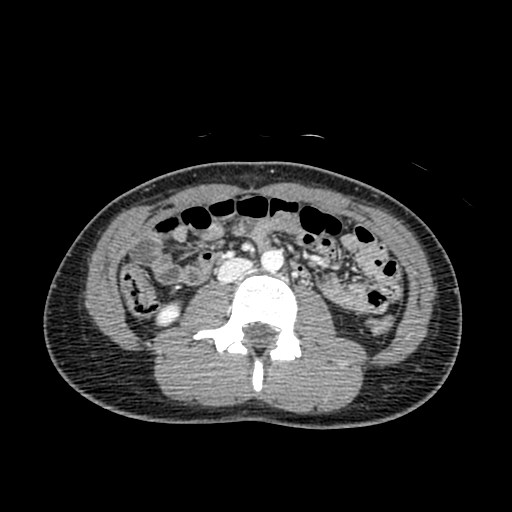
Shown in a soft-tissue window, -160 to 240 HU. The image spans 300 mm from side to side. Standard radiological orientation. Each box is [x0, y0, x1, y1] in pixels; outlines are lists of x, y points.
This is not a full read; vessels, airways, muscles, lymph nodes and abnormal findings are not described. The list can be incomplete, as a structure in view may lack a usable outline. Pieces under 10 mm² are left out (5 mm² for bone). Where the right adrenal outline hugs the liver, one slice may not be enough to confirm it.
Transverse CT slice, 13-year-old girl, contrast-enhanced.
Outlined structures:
| Structure | Location |
|---|---|
| Large intestine | [119, 261, 162, 321]; [365, 314, 395, 335]; 7.8 cm² |
| Small intestine | outline 248,195 298,200 367,226 401,263 404,281 400,300 381,314 352,311 331,302 320,291 314,270 333,272 340,284 365,282 368,278 341,243 343,256 334,262 325,255 300,246 293,233 273,229 269,232 272,248 260,253 251,238 231,232 231,226 238,221 237,214 221,221 225,232 218,239 204,240 188,229 184,241 172,236 163,243 162,250 169,253 177,264 193,262 200,250 214,252 210,275 199,285 182,282 162,286 146,265 130,258 129,251 134,244 165,218 198,204; [289, 258, 310, 278]; 50.1 cm² |
| Right kidney | [156, 300, 183, 326]; 1.7 cm² |
| Bones | outline 262,276 279,280 283,278 282,281 294,296 297,309 293,334 299,341 299,357 292,360 273,360 270,352 277,347 280,332 274,326 258,320 242,326 243,338 240,341 246,349 244,354 230,353 226,348 218,351 211,337 194,338 201,330 216,329 225,325 230,318 231,306 239,286 249,278; [252, 360, 263, 391] |
| Skin surface | outline 270,160 317,166 374,186 411,209 437,237 455,271 462,314 459,350 438,391 416,409 384,423 305,429 259,420 155,423 119,415 75,391 50,360 44,342 43,312 54,273 88,221 118,195 161,174 207,162 |